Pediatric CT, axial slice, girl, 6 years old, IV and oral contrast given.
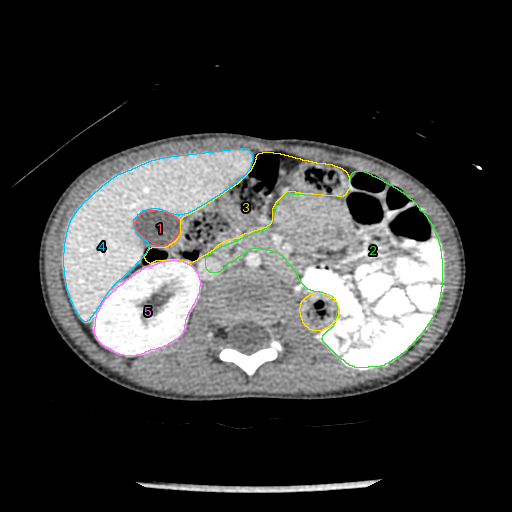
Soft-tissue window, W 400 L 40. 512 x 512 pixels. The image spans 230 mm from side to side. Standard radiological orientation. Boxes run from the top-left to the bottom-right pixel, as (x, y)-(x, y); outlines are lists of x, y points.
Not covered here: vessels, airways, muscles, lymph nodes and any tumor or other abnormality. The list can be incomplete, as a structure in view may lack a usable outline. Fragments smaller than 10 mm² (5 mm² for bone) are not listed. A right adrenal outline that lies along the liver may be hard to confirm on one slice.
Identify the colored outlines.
1: gallbladder
2: small intestine
3: large intestine
4: liver
5: right kidney
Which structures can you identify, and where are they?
The liver is at outline (240, 148) (252, 153) (251, 166) (242, 178) (219, 195) (184, 214) (152, 208) (137, 215) (133, 226) (149, 244) (146, 253) (111, 288) (90, 319) (83, 321) (68, 295) (63, 267) (66, 231) (81, 204) (117, 174) (148, 161). The right kidney is at outline (170, 260) (191, 265) (200, 279) (199, 293) (187, 315) (183, 333) (167, 345) (136, 355) (119, 354) (102, 345) (96, 339) (94, 326) (96, 313) (104, 299) (144, 267). Gallbladder at (135, 210)-(180, 245). The large intestine is at outline (262, 152) (340, 167) (349, 176) (349, 189) (343, 196) (287, 191) (275, 203) (272, 221) (266, 227) (226, 240) (193, 262) (168, 259) (149, 263) (145, 260) (144, 255) (149, 248) (165, 247) (178, 237) (183, 216) (236, 184) (251, 169) (256, 155); (299, 293)-(339, 330). Small intestine at outline (354, 171) (367, 172) (412, 199) (431, 222) (441, 250) (442, 286) (435, 314) (407, 350) (380, 366) (349, 365) (322, 341) (322, 335) (335, 321) (336, 302) (325, 293) (307, 289) (278, 253) (252, 248) (218, 272) (209, 272) (205, 267) (205, 257) (213, 250) (265, 228) (272, 219) (276, 203) (285, 194) (339, 196) (348, 189) (350, 175). Bones at outline (273, 342) (278, 343) (280, 346) (280, 348) (276, 351) (276, 357) (272, 360) (263, 362) (251, 374) (247, 373) (237, 364) (231, 361) (224, 361) (220, 358) (219, 355) (222, 350) (227, 348) (235, 350) (242, 354) (251, 355) (260, 350) (270, 348). Skin surface: outline (204, 132) (236, 133) (262, 140) (311, 140) (349, 148) (405, 172) (441, 202) (462, 243) (465, 277) (454, 320) (442, 342) (421, 365) (387, 386) (346, 397) (188, 401) (157, 397) (124, 387) (95, 371) (69, 347) (50, 318) (39, 275) (40, 243) (58, 199) (83, 171) (112, 154) (153, 140).